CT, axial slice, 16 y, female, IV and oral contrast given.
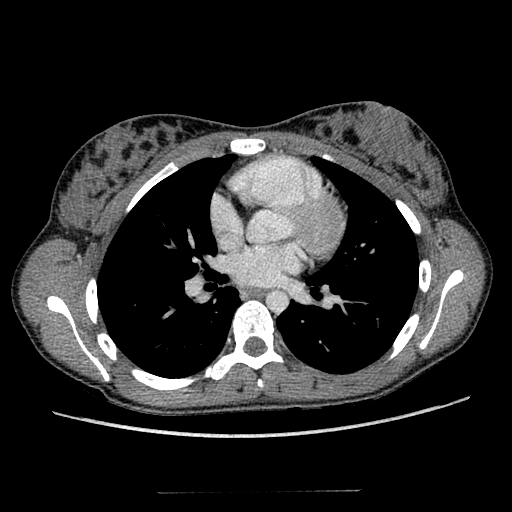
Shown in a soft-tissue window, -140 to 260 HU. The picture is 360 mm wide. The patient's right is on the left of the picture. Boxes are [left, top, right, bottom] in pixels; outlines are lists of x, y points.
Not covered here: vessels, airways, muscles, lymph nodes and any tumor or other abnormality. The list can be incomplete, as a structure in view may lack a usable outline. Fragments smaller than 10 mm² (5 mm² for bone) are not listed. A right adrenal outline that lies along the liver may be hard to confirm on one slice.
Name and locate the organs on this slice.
The right breast is at outline 152,114 211,121 229,131 208,133 178,144 146,167 111,200 87,237 75,238 66,234 54,220 51,206 54,188 67,161 97,134 130,118. Right lung: outline 226,156 231,161 217,180 208,204 214,247 209,251 202,249 190,227 186,228 190,260 197,268 183,281 182,292 191,305 214,305 221,299 229,303 225,337 213,357 194,371 177,374 152,371 120,348 104,318 98,283 106,255 129,214 155,186 191,164 with a hole 171,238 178,247 176,251 163,245 with a hole 169,305 178,309 162,320 160,316; [209, 273, 215, 278]. Heart at outline 270,153 295,156 312,164 338,190 348,214 343,236 328,260 304,280 283,288 245,286 233,281 218,252 211,220 212,195 223,174 241,160. Vertebral canal: [245, 337, 265, 356]. Esophagus: [253, 289, 264, 297]. The left breast is at outline 362,101 384,104 400,111 437,148 447,166 453,192 452,206 446,216 433,221 399,179 351,153 323,140 271,126 323,106. The left lung is at outline 317,159 351,172 382,194 408,226 417,257 415,292 409,312 393,340 372,361 343,372 322,369 297,356 286,343 277,323 280,315 293,306 314,306 323,310 338,307 346,315 347,305 354,302 333,292 328,283 309,281 338,251 349,219 347,201 336,184 315,163. Bone: outline 50,296 58,297 66,305 73,319 75,330 79,338 86,349 94,357 97,358 105,369 109,376 107,380 104,379 99,369 82,349 69,320 63,314 52,311 47,306 47,299; [85, 280, 97, 322]; outline 104,333 111,339 116,348 115,359 110,358 103,351 98,343 98,336; outline 172,162 177,169 154,184 141,196 131,208 128,209 128,206 132,198 138,190 148,180; outline 137,369 161,378 184,380 190,379 191,381 181,388 171,390 159,390 139,381 133,373 134,370; outline 251,300 262,304 269,313 273,327 272,350 281,357 281,361 268,361 258,368 250,367 242,362 236,362 219,379 207,376 206,371 209,368 212,368 223,356 234,352 236,342 233,321 238,309 with a hole 251,335 260,337 268,347 266,352 257,357 248,355 242,349 245,341; [230, 139, 264, 154]; [257, 380, 262, 386]; [324, 155, 330, 159]; outline 414,315 416,315 418,318 416,328 406,344 396,355 392,357 391,355 395,349 394,342 396,338 406,322; outline 398,200 407,206 419,222 419,232 415,232 411,228 396,204; [419, 261, 431, 291]; outline 456,270 459,270 463,274 463,277 461,281 452,286 446,292 441,303 441,310 435,328 425,347 421,348 419,345 430,330 440,307 441,292 443,287 449,276. The body surface (skin) is at outline 360,101 378,102 399,110 431,139 447,165 461,207 489,252 492,277 487,299 472,333 451,356 394,391 368,401 321,409 207,415 152,415 121,407 68,377 41,356 14,309 12,279 22,256 48,218 62,170 86,141 122,120 146,114 180,114 237,126 262,126 322,106.